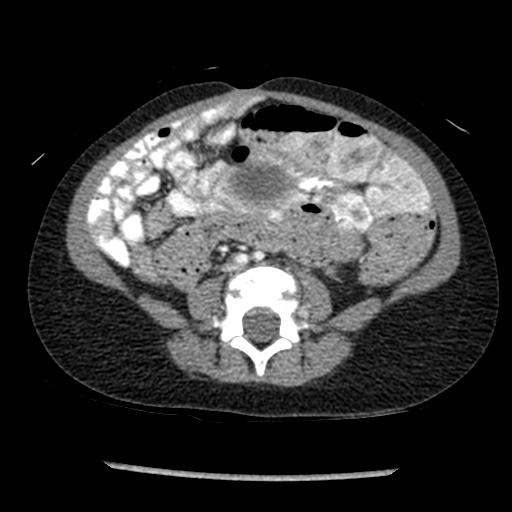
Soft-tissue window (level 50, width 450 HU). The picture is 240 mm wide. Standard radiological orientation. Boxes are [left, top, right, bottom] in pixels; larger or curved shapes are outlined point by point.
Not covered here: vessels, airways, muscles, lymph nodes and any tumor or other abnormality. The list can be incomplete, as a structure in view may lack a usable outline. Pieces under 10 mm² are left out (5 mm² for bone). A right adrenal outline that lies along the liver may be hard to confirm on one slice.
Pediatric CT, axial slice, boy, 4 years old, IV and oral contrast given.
Outlined structures:
| Label | Position |
|---|---|
| Small intestine | outline 247,94 256,95 232,114 235,133 230,140 215,145 203,137 192,144 200,171 218,159 234,167 241,164 252,150 264,150 286,154 308,173 335,180 344,188 331,196 329,204 316,198 300,197 280,219 264,211 180,215 166,199 176,186 165,171 158,170 158,188 150,194 139,195 132,204 132,210 142,216 141,230 145,240 131,246 130,267 122,266 105,254 90,236 87,217 94,195 112,166 153,130; 36.8 cm² |
| Large intestine | outline 300,201 314,201 324,206 336,222 348,222 361,236 362,253 342,264 333,275 296,261 283,249 273,253 234,239 217,243 207,260 209,269 188,292 172,282 146,281 132,267 131,256 135,248 154,248 182,226 218,215 240,217 249,214 262,214 278,223; outline 162,201 166,201 169,204 174,216 175,224 168,231 151,239 148,237 144,229 146,217 151,207; outline 266,96 289,100 355,122 412,168 430,196 426,208 433,207 437,212 431,245 415,267 385,285 361,283 360,260 371,247 368,231 361,231 345,217 336,218 332,208 334,196 343,193 347,186 334,177 303,167 286,151 254,145 240,134 237,114 245,106; 59.4 cm² |
| Urinary bladder | outline 257,165 269,165 280,168 290,183 289,189 272,201 249,201 239,198 230,184 232,174 239,168; 4.0 cm² |
| Bones | outline 259,267 280,270 293,279 295,290 292,293 286,290 281,296 285,300 297,302 290,316 300,327 297,330 298,340 289,348 272,354 265,362 261,375 257,373 254,361 244,351 233,347 230,339 224,341 221,337 222,328 214,325 215,319 220,323 227,316 227,295 230,294 235,298 240,294 238,289 229,288 230,282 239,275 with a hole 254,306 267,306 281,319 279,327 281,337 261,352 241,335 242,316 |
| Skin surface | outline 290,76 342,86 382,103 422,131 458,170 480,210 497,269 497,318 491,338 479,359 453,385 411,409 350,419 262,419 231,413 150,407 107,397 73,379 44,347 34,327 28,303 28,269 34,241 50,198 67,170 95,140 141,104 166,90 202,81 248,87 |